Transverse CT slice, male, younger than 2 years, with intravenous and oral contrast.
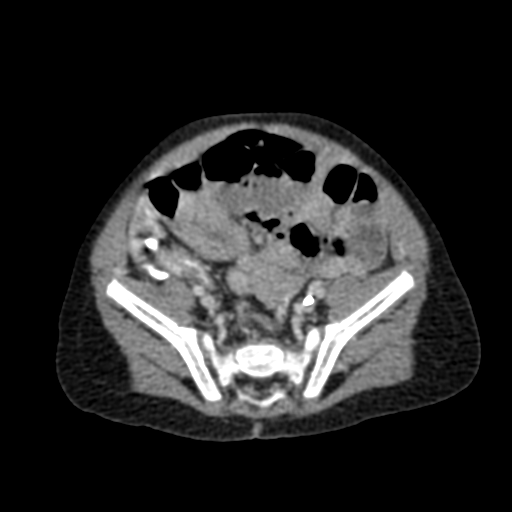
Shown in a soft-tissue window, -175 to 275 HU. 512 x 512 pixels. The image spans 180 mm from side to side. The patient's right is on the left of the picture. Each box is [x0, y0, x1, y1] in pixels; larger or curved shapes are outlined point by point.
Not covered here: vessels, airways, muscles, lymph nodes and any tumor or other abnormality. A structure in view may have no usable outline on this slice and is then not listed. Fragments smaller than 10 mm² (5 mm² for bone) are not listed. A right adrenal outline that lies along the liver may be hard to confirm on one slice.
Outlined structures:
| Label | Position |
|---|---|
| Small intestine | outline 244,127 290,136 357,165 373,178 385,204 388,233 387,255 378,268 363,276 342,274 330,280 312,278 302,286 287,290 270,308 229,286 225,273 232,261 199,257 211,276 215,286 213,290 194,279 163,269 142,251 138,255 141,269 136,266 128,249 127,229 145,182 189,160 226,133 |
| Large intestine | [140, 254, 169, 280]; outline 295,289 297,289 297,291 289,303 285,323 280,329 276,331 268,331 257,322 251,319 242,318 236,310 236,304 238,302 245,301 252,307 261,311 270,318 274,314 280,300 287,293 |
| Skeleton | outline 114,279 134,295 174,321 178,326 192,328 196,331 196,340 203,362 220,395 219,399 209,400 204,396 181,354 165,337 107,294 107,287; outline 313,329 318,332 319,342 309,352 309,360 302,370 301,380 298,383 284,370 277,370 262,376 251,375 238,370 233,372 229,381 223,385 212,360 211,352 203,341 204,336 208,335 212,341 215,355 222,361 230,354 234,356 239,349 249,345 273,345 279,348 285,356 290,353 298,357 304,353 306,338; [265, 392, 283, 404]; outline 403,271 411,276 413,285 360,328 344,344 319,392 313,397 306,397 304,392 316,365 320,344 325,335 325,327 349,316 |
| Outer skin contour | outline 250,112 303,112 330,120 372,147 411,188 443,239 477,324 480,361 475,376 464,389 431,405 374,417 334,431 238,441 191,439 150,427 127,425 83,411 69,400 56,374 58,317 76,254 101,208 139,160 173,130 208,116 |